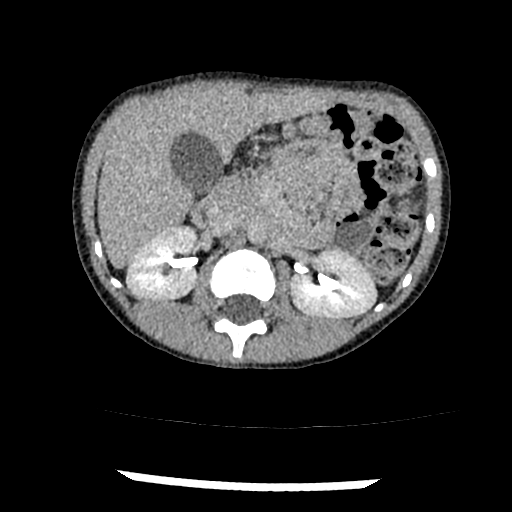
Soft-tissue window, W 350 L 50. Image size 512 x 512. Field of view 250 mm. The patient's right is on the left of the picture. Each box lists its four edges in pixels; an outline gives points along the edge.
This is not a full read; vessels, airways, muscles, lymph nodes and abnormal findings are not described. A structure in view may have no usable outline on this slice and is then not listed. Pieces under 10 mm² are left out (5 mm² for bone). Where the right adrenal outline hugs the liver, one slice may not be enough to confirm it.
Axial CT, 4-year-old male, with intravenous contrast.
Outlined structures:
| Organ or tissue | Where |
|---|---|
| Liver | outline (202, 96) (317, 99) (332, 100) (333, 103) (295, 117) (262, 123) (238, 140) (227, 162) (206, 133) (196, 129) (176, 133) (169, 144) (168, 162) (176, 180) (193, 196) (189, 209) (180, 223) (152, 236) (125, 266) (116, 267) (106, 252) (98, 219) (102, 164) (111, 141) (129, 120) (147, 108) |
| Right kidney | outline (177, 226) (192, 228) (197, 240) (191, 249) (174, 256) (169, 261) (168, 268) (170, 270) (183, 267) (194, 268) (197, 272) (194, 287) (188, 294) (176, 299) (153, 297) (142, 300) (135, 297) (131, 294) (126, 280) (130, 262) (152, 238) |
| Gallbladder | outline (187, 131) (199, 132) (209, 138) (221, 157) (223, 172) (212, 189) (206, 193) (198, 193) (185, 186) (176, 177) (170, 164) (169, 154) (173, 139) (178, 134) |
| Duodenum | left=189, top=202, right=209, bottom=229; left=234, top=206, right=255, bottom=222; left=271, top=232, right=281, bottom=257 |
| Pancreas | left=202, top=178, right=257, bottom=214 |
| Spinal canal | left=223, top=294, right=262, bottom=325 |
| Small intestine | outline (362, 136) (371, 137) (377, 146) (374, 178) (386, 197) (371, 213) (371, 233) (356, 255) (333, 247) (299, 248) (277, 230) (252, 223) (258, 213) (255, 206) (259, 193) (257, 171) (267, 153) (305, 138) (326, 140) (329, 151) (350, 152) |
| Large intestine | outline (339, 102) (348, 107) (373, 108) (390, 113) (411, 137) (421, 163) (423, 205) (420, 233) (411, 248) (404, 273) (384, 286) (375, 281) (359, 258) (360, 251) (372, 235) (372, 216) (388, 196) (376, 176) (380, 151) (375, 138) (368, 134) (360, 135) (353, 147) (346, 151) (329, 149) (326, 137) (305, 136) (287, 140) (282, 133) (283, 125) |
| Left kidney | outline (322, 250) (336, 250) (347, 254) (364, 267) (376, 287) (376, 300) (368, 310) (352, 317) (328, 318) (308, 315) (294, 305) (290, 293) (291, 278) (295, 274) (308, 273) (314, 258) |
| Bones | left=95, top=242, right=101, bottom=256; left=111, top=278, right=120, bottom=287; left=210, top=249, right=275, bottom=301; outline (222, 319) (226, 319) (238, 326) (248, 324) (256, 320) (262, 320) (266, 326) (266, 330) (262, 334) (255, 332) (251, 333) (244, 342) (241, 355) (239, 357) (235, 357) (233, 355) (234, 347) (230, 336) (226, 332) (216, 331) (214, 327) (215, 323); left=375, top=304, right=382, bottom=311; left=402, top=274, right=411, bottom=286; left=424, top=158, right=436, bottom=176; left=426, top=214, right=434, bottom=232 |
| Skin surface | outline (206, 70) (384, 82) (406, 93) (422, 109) (437, 133) (450, 182) (448, 230) (437, 267) (421, 294) (402, 314) (345, 355) (314, 365) (286, 369) (227, 368) (187, 361) (157, 349) (125, 328) (102, 302) (84, 270) (74, 234) (72, 191) (78, 157) (93, 122) (112, 99) (129, 88) |